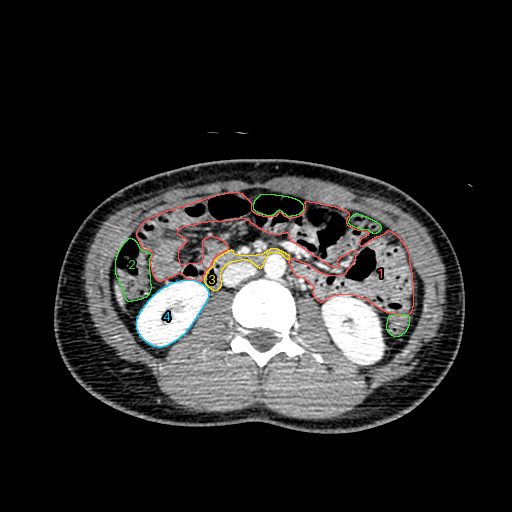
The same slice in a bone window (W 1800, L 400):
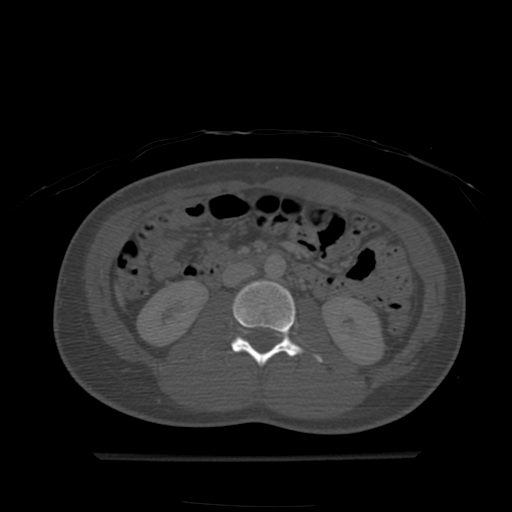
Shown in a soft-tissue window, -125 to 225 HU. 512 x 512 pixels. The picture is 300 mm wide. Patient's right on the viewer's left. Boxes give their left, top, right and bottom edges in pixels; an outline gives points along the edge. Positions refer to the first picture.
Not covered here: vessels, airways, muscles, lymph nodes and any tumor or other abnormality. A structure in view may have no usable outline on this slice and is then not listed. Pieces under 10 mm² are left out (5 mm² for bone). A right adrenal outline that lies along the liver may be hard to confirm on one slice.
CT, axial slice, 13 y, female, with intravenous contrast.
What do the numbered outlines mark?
1: small intestine
2: large intestine
3: duodenum
4: right kidney
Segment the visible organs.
Liver: left=114, top=282, right=124, bottom=307. The large intestine is at left=115, top=238, right=151, bottom=301; left=253, top=194, right=303, bottom=216; left=348, top=213, right=381, bottom=233; left=386, top=314, right=409, bottom=336; 12.3 cm². The small intestine is at outline (228, 192) (242, 193) (251, 202) (255, 213) (269, 217) (279, 211) (289, 218) (298, 216) (305, 208) (305, 201) (346, 210) (349, 213) (347, 224) (369, 233) (360, 240) (361, 246) (387, 230) (393, 232) (409, 253) (413, 282) (411, 312) (389, 313) (351, 294) (333, 295) (318, 301) (313, 295) (313, 286) (303, 277) (296, 276) (288, 261) (294, 258) (322, 273) (340, 275) (352, 264) (356, 251) (345, 254) (337, 261) (339, 266) (332, 267) (291, 241) (286, 232) (266, 232) (245, 218) (201, 222) (178, 229) (177, 233) (186, 239) (178, 250) (181, 264) (201, 262) (202, 240) (208, 236) (223, 240) (228, 248) (214, 258) (201, 281) (188, 279) (181, 273) (158, 281) (151, 269) (152, 253) (142, 248) (136, 236) (140, 225) (161, 212); 49.4 cm². Right kidney: outline (180, 280) (194, 280) (203, 284) (209, 292) (208, 298) (183, 335) (168, 345) (153, 346) (139, 335) (136, 329) (136, 319) (144, 305) (156, 292) (168, 284); 11.3 cm². The duodenum is at outline (270, 248) (277, 248) (285, 252) (289, 255) (289, 259) (285, 258) (278, 252) (270, 252) (265, 258) (261, 268) (257, 267) (252, 262) (246, 259) (232, 261) (221, 270) (221, 286) (217, 290) (213, 290) (205, 284) (204, 277) (206, 272) (213, 265) (214, 260) (228, 250) (231, 249) (235, 254) (240, 255) (255, 255) (261, 254); 3.5 cm². Left kidney at outline (337, 296) (357, 298) (367, 304) (376, 314) (384, 342) (383, 356) (376, 363) (359, 365) (352, 362) (329, 334) (322, 318) (321, 308) (324, 302); 11.0 cm². Bones at outline (269, 280) (283, 286) (291, 300) (295, 309) (294, 323) (297, 323) (297, 327) (293, 324) (288, 336) (303, 351) (292, 357) (283, 351) (278, 352) (260, 366) (245, 351) (230, 353) (231, 342) (238, 335) (247, 340) (254, 349) (263, 353) (271, 349) (282, 338) (276, 334) (279, 333) (278, 331) (268, 327) (244, 327) (233, 316) (232, 304) (242, 288) (255, 282); left=313, top=354, right=322, bottom=362. The skin surface is at outline (230, 158) (305, 160) (366, 174) (406, 192) (440, 224) (453, 246) (463, 275) (463, 334) (447, 374) (412, 411) (371, 428) (285, 428) (256, 420) (211, 427) (165, 425) (128, 415) (103, 403) (83, 389) (70, 374) (54, 337) (54, 297) (64, 255) (82, 221) (105, 198) (137, 180) (189, 164).